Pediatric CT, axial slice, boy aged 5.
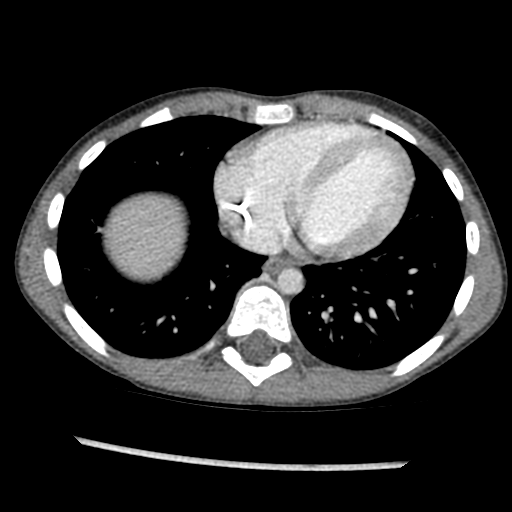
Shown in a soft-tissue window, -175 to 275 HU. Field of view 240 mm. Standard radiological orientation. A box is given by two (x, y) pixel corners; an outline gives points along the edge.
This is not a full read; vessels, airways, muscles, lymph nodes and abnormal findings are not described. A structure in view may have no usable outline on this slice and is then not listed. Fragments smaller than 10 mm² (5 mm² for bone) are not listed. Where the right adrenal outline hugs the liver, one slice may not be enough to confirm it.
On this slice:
- Spinal canal: outline (256, 329) (262, 330) (267, 333) (271, 337) (273, 342) (272, 354) (264, 362) (249, 361) (243, 356) (241, 351) (244, 339) (253, 330)
- Right lung: outline (199, 112) (230, 116) (259, 126) (254, 135) (227, 154) (217, 168) (213, 189) (221, 231) (239, 246) (267, 258) (260, 275) (237, 294) (225, 323) (202, 346) (168, 359) (132, 357) (111, 347) (78, 313) (65, 293) (55, 246) (64, 200) (79, 173) (113, 139) (136, 128) with a hole (142, 195) (158, 195) (174, 201) (182, 213) (185, 232) (181, 252) (173, 264) (149, 279) (137, 278) (123, 271) (110, 255) (104, 234) (112, 213) (124, 202)
- Left lung: outline (401, 141) (415, 146) (437, 167) (459, 206) (465, 226) (463, 277) (446, 318) (425, 342) (397, 361) (381, 367) (343, 367) (321, 359) (304, 345) (292, 323) (290, 303) (305, 287) (305, 266) (337, 263) (361, 256) (378, 246) (399, 224) (416, 180) (411, 159) with a hole (328, 306) (333, 311) (324, 320) (321, 312)
- Heart: outline (306, 120) (348, 121) (371, 128) (394, 139) (409, 160) (412, 186) (401, 216) (382, 239) (356, 255) (315, 260) (258, 253) (232, 242) (222, 229) (214, 184) (224, 156) (237, 144) (262, 130)
- Esophagus: (264, 257)-(282, 274)
- Liver: outline (139, 192) (174, 196) (185, 207) (188, 219) (185, 253) (168, 275) (151, 283) (137, 283) (119, 275) (102, 247) (103, 225) (110, 209) (121, 199)
- Bones: outline (48, 248) (54, 252) (59, 266) (60, 281) (56, 285) (54, 285) (49, 280) (45, 270) (43, 256) (45, 250); (47, 194)-(63, 227); outline (66, 305) (71, 307) (100, 337) (104, 343) (104, 350) (106, 354) (96, 351) (79, 335) (70, 323) (66, 315); (79, 141)-(104, 168); (141, 108)-(171, 125); outline (227, 347) (233, 348) (239, 354) (241, 360) (249, 366) (267, 366) (271, 360) (280, 353) (285, 353) (289, 356) (291, 363) (286, 368) (267, 377) (258, 385) (254, 385) (243, 374) (224, 359) (222, 350); outline (255, 286) (263, 286) (272, 290) (283, 302) (290, 333) (288, 341) (272, 337) (261, 328) (256, 328) (248, 334) (243, 335) (234, 336) (228, 333) (228, 327) (239, 297) (246, 290); outline (282, 104) (290, 106) (293, 110) (293, 116) (287, 122) (258, 123) (255, 120) (258, 106) (267, 107); outline (372, 114) (376, 114) (389, 120) (406, 130) (415, 139) (415, 143) (408, 141) (389, 129) (383, 128) (369, 121) (369, 118); outline (440, 335) (443, 336) (443, 339) (440, 344) (421, 363) (403, 374) (393, 374) (402, 360) (431, 339); (443, 168)-(463, 199); (454, 276)-(474, 314); (466, 222)-(479, 254)
- Skin surface: outline (199, 87) (267, 95) (313, 90) (360, 90) (393, 100) (432, 123) (469, 169) (487, 206) (510, 269) (510, 292) (493, 323) (453, 357) (400, 389) (377, 399) (337, 407) (220, 406) (187, 402) (133, 385) (73, 349) (36, 313) (18, 284) (15, 253) (26, 215) (58, 162) (91, 129) (146, 99)